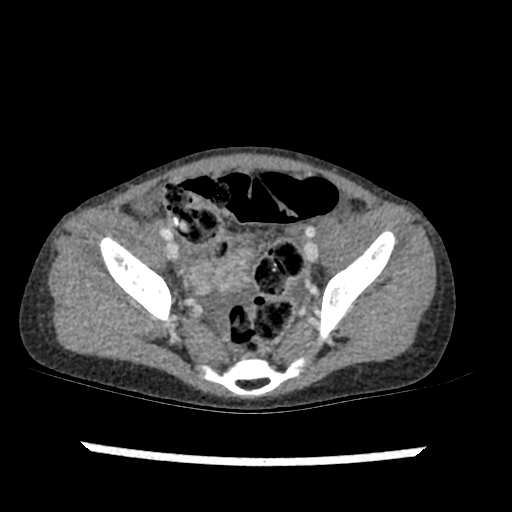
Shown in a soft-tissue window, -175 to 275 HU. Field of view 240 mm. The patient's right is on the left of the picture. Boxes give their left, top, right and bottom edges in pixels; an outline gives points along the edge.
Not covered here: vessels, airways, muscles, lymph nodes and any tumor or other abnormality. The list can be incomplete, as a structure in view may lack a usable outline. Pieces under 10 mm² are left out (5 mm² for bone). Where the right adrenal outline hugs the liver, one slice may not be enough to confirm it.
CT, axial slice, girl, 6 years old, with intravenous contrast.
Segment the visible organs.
[{"structure": "small intestine", "location": ["left=129, top=184, right=161, bottom=217", "outline (239, 233) (248, 233) (255, 240) (256, 252) (248, 270) (251, 286) (226, 295) (214, 292) (198, 297) (191, 295) (183, 286) (178, 272) (180, 247) (205, 252) (213, 264) (219, 264) (226, 261) (233, 253)"], "area": "about 8.5 cm² on this slice"},
{"structure": "large intestine", "location": ["outline (238, 169) (320, 174) (339, 187) (340, 202) (331, 213) (292, 225) (240, 225) (225, 217) (223, 221) (233, 234) (235, 245) (225, 260) (215, 263) (206, 251) (189, 247) (171, 231) (164, 215) (162, 189) (167, 181)", "outline (282, 236) (288, 236) (296, 242) (307, 264) (302, 277) (290, 291) (297, 306) (293, 321) (277, 343) (265, 344) (258, 339) (251, 318) (250, 297) (255, 288) (250, 270) (262, 250)"], "area": "about 32.5 cm² on this slice"},
{"structure": "rectum", "location": ["left=227, top=302, right=267, bottom=357"], "area": "about 3.2 cm² on this slice"},
{"structure": "skeleton", "location": ["outline (105, 238) (116, 242) (163, 280) (171, 297) (169, 312) (165, 319) (158, 318) (149, 312) (114, 279) (106, 265) (100, 247)", "outline (243, 360) (261, 360) (271, 369) (279, 373) (285, 372) (294, 362) (298, 360) (301, 360) (302, 363) (296, 375) (285, 379) (269, 391) (257, 394) (252, 392) (262, 388) (269, 382) (266, 377) (238, 379) (235, 383) (244, 392) (235, 393) (224, 385) (208, 379) (205, 375) (206, 369) (208, 368) (221, 376)", "outline (385, 232) (389, 232) (393, 236) (393, 247) (387, 262) (377, 276) (355, 298) (335, 326) (323, 337) (320, 333) (319, 313) (326, 286) (335, 275) (353, 263)"]},
{"structure": "outer skin contour", "location": ["outline (242, 146) (298, 152) (337, 166) (408, 201) (426, 217) (447, 253) (455, 293) (449, 339) (433, 369) (418, 381) (396, 389) (292, 407) (244, 411) (151, 397) (66, 375) (38, 362) (27, 350) (21, 336) (20, 307) (36, 258) (57, 223) (86, 200) (156, 167) (205, 150)"]}]